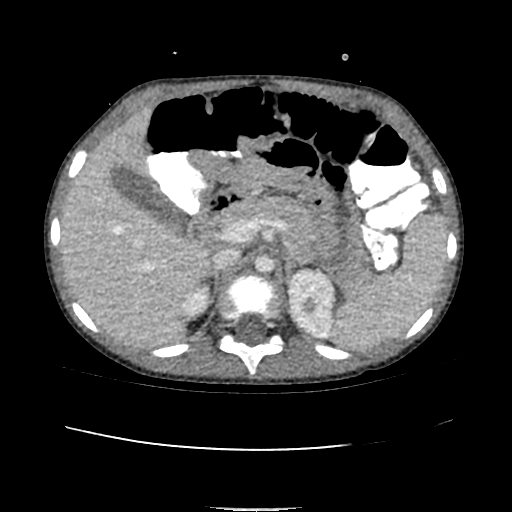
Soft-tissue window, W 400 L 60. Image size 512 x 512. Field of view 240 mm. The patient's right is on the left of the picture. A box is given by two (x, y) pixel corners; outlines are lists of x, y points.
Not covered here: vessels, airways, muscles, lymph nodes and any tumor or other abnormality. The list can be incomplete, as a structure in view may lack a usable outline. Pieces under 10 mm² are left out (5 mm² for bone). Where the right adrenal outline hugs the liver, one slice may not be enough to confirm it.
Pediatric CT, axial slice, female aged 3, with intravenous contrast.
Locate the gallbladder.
Outline (117, 162) (127, 163) (140, 169) (172, 202) (175, 209) (175, 220) (172, 223) (163, 223) (149, 216) (116, 191) (110, 183) (108, 171) (110, 166); area 4.9 cm².
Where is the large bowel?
Outline (248, 85) (263, 86) (275, 93) (276, 110) (287, 122) (290, 132) (286, 136) (275, 135) (258, 140) (243, 138) (243, 155) (239, 158) (207, 152) (192, 153) (191, 161) (209, 187) (199, 195) (199, 207) (188, 215) (150, 173) (145, 142) (152, 109) (167, 98) (194, 93) (212, 94); outline (365, 108) (405, 138) (411, 162) (429, 189) (427, 208) (401, 232) (399, 259) (394, 267) (385, 271) (375, 267) (362, 237) (363, 214) (354, 200) (349, 179) (349, 167) (364, 140) (361, 110); area 39.4 cm².
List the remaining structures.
Liver: outline (147, 107) (150, 109) (143, 138) (147, 171) (133, 163) (113, 161) (107, 168) (107, 182) (133, 208) (205, 250) (211, 261) (201, 279) (179, 303) (178, 314) (185, 324) (185, 334) (172, 343) (159, 346) (126, 343) (93, 320) (70, 286) (61, 247) (68, 197) (81, 169) (107, 135); area 41.4 cm²
Right kidney: (180, 284)-(210, 320); area 1.8 cm²
Duodenum: outline (227, 188) (239, 190) (243, 193) (246, 199) (214, 221) (200, 246) (193, 244) (189, 240) (186, 233) (190, 220) (208, 200) (220, 191); area 3.3 cm²
Small bowel: outline (279, 90) (298, 90) (349, 106) (358, 112) (362, 121) (361, 145) (347, 166) (347, 179) (353, 203) (360, 214) (359, 233) (368, 264) (343, 287) (322, 267) (301, 263) (296, 257) (296, 248) (307, 246) (313, 232) (304, 192) (217, 182) (206, 176) (192, 159) (194, 154) (202, 154) (240, 160) (245, 156) (243, 141) (289, 136) (291, 126) (278, 109); area 32.0 cm²
Right adrenal: (206, 270)-(218, 306)
Pancreas: outline (273, 196) (290, 197) (304, 206) (309, 215) (311, 226) (311, 235) (306, 244) (299, 244) (294, 239) (287, 225) (279, 219) (262, 217) (245, 218) (237, 220) (223, 228) (219, 227) (216, 223) (223, 216) (248, 201); (344, 270)-(372, 297); area 5.5 cm²
Vertebral canal: (236, 316)-(266, 344)
Left adrenal: (284, 262)-(292, 283)
Left kidney: outline (301, 269) (311, 269) (320, 272) (326, 275) (332, 282) (334, 289) (333, 311) (329, 335) (326, 338) (310, 334) (292, 316) (289, 302) (289, 283) (293, 275); area 5.7 cm²
Spleen: outline (426, 213) (440, 214) (446, 226) (443, 272) (427, 304) (401, 333) (379, 345) (354, 350) (334, 344) (330, 334) (338, 308) (363, 284) (401, 265) (405, 232) (416, 217); area 17.7 cm²
Bone: (50, 219)-(60, 244); (69, 151)-(86, 177); (73, 304)-(96, 330); (154, 344)-(187, 357); outline (225, 336) (230, 336) (235, 342) (245, 344) (249, 347) (253, 347) (259, 344) (266, 344) (274, 336) (277, 336) (281, 340) (281, 350) (277, 353) (264, 355) (259, 360) (255, 366) (255, 370) (252, 373) (244, 361) (237, 354) (227, 352) (221, 349) (220, 344); (228, 276)-(272, 317); (316, 345)-(348, 359); (407, 309)-(431, 336); (433, 170)-(445, 193); (447, 234)-(456, 257)
Body surface (skin): outline (218, 76) (316, 78) (373, 88) (398, 102) (441, 155) (452, 176) (461, 207) (461, 270) (453, 297) (439, 323) (417, 347) (399, 360) (350, 379) (310, 385) (237, 386) (167, 381) (138, 374) (113, 361) (88, 343) (64, 315) (46, 268) (44, 219) (52, 185) (66, 155) (82, 134) (131, 89) (160, 79)